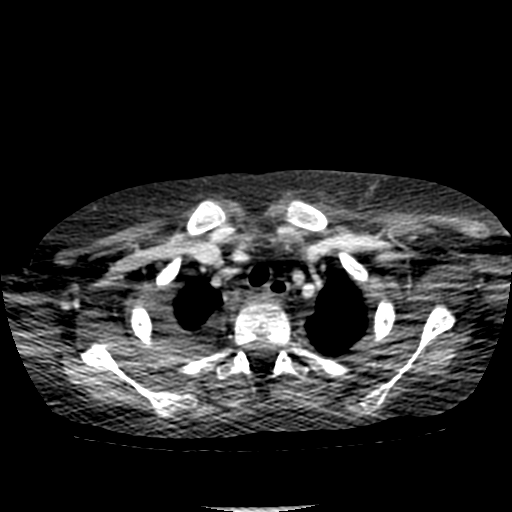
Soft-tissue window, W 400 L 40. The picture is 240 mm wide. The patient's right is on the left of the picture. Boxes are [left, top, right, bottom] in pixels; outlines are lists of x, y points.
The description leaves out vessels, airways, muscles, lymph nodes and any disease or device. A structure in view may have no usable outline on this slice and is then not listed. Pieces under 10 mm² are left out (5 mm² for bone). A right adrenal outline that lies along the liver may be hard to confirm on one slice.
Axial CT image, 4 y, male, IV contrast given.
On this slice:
- Right lung: [173, 275, 222, 330]
- Vertebral canal: [248, 341, 276, 365]
- Esophagus: [263, 279, 289, 296]
- Left lung: outline 329,258 335,259 348,273 373,307 372,325 368,333 355,345 351,353 336,358 325,357 312,348 304,335 302,320 304,305 321,286 320,272
- Bone: outline 96,344 105,345 105,350 115,362 117,367 128,378 148,391 165,392 170,394 190,394 195,398 195,400 187,404 187,407 179,409 171,415 163,415 159,413 153,406 152,402 128,381 120,378 111,370 89,365 83,360 82,355; [132, 308, 150, 343]; [156, 258, 179, 284]; [186, 353, 225, 373]; [188, 202, 224, 234]; [231, 352, 248, 372]; [235, 300, 289, 343]; [274, 351, 294, 373]; [288, 202, 326, 230]; outline 295,349 302,350 325,360 330,360 340,366 343,369 343,371 336,375 329,373 324,369 320,363 312,357 301,355; [340, 254, 367, 279]; outline 398,375 398,378 384,393 381,405 378,408 369,409 362,403 364,398 368,394 378,390 380,387 388,383; [375, 303, 393, 339]; outline 438,307 444,309 453,318 451,326 431,339 419,351 417,356 412,361 411,366 406,370 400,372 401,369 417,352 420,346 424,327 428,318 432,312
- Body surface (skin): outline 287,169 373,172 436,182 478,201 510,229 510,302 485,367 467,396 441,413 400,417 352,429 264,432 202,440 125,435 78,423 53,409 22,359 1,301 1,256 25,258 64,218 98,198 125,188 208,174